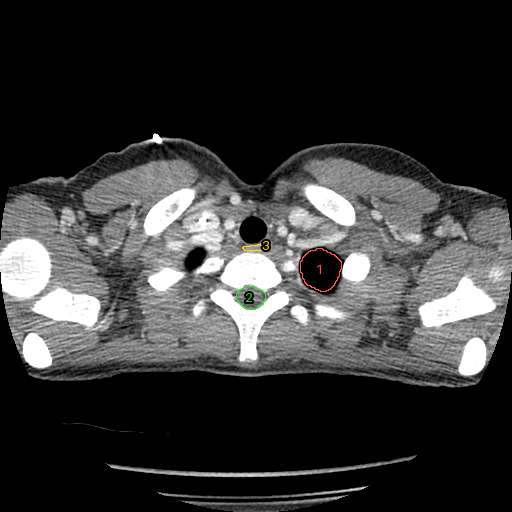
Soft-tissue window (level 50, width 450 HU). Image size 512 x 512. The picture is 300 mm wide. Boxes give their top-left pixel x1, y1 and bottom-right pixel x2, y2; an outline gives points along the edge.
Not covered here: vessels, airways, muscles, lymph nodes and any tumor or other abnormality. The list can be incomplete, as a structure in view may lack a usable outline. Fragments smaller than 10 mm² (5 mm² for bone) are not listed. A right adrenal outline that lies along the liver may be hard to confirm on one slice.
Axial CT, 14 y, male.
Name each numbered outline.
1: left lung
2: spinal canal
3: esophagus
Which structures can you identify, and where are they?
- Spinal canal: x1=236 y1=286 x2=265 y2=309
- Right lung: x1=188 y1=250 x2=202 y2=265
- Left lung: x1=300 y1=248 x2=341 y2=291
- Esophagus: x1=242 y1=241 x2=270 y2=250
- Bones: x1=0 y1=238 x2=50 y2=299; x1=23 y1=332 x2=52 y2=367; outline [59, 287, 66, 289, 72, 294, 86, 294, 93, 296, 99, 302, 97, 319, 89, 329, 86, 328, 88, 327, 86, 325, 76, 321, 54, 320, 43, 314, 37, 313, 32, 309, 38, 300]; outline [182, 189, 189, 189, 193, 192, 193, 197, 185, 209, 158, 234, 146, 233, 144, 221, 151, 208, 160, 200]; x1=148 y1=267 x2=181 y2=291; x1=193 y1=301 x2=203 y2=316; x1=199 y1=258 x2=223 y2=272; outline [218, 289, 230, 292, 234, 301, 246, 309, 257, 309, 270, 296, 278, 291, 283, 291, 290, 295, 288, 296, 290, 298, 288, 302, 271, 313, 262, 324, 257, 335, 258, 341, 255, 346, 257, 357, 255, 359, 246, 358, 240, 360, 240, 332, 237, 324, 233, 318, 210, 297, 210, 295]; x1=220 y1=252 x2=281 y2=291; x1=283 y1=261 x2=295 y2=270; x1=291 y1=305 x2=307 y2=323; outline [313, 185, 329, 189, 339, 194, 351, 204, 354, 210, 354, 217, 351, 224, 345, 225, 336, 222, 322, 213, 310, 201, 306, 191, 307, 188]; x1=317 y1=306 x2=338 y2=317; x1=342 y1=254 x2=369 y2=282; outline [464, 276, 466, 276, 474, 286, 486, 294, 495, 304, 495, 307, 491, 311, 482, 314, 446, 322, 439, 326, 433, 325, 426, 327, 419, 313, 420, 306, 434, 299, 445, 297, 454, 291]; x1=458 y1=337 x2=486 y2=374
- Skin surface: outline [161, 137, 189, 140, 207, 148, 249, 182, 263, 179, 290, 156, 312, 146, 343, 142, 376, 144, 414, 158, 447, 182, 478, 188, 497, 196, 510, 212, 510, 299, 481, 375, 462, 387, 432, 387, 328, 373, 244, 377, 203, 371, 141, 372, 79, 381, 47, 380, 32, 374, 20, 355, 1, 300, 1, 212, 9, 194, 25, 182, 67, 176, 110, 152, 149, 138, 158, 143]